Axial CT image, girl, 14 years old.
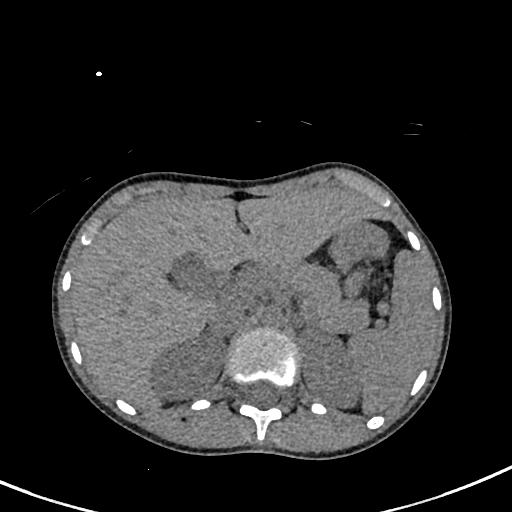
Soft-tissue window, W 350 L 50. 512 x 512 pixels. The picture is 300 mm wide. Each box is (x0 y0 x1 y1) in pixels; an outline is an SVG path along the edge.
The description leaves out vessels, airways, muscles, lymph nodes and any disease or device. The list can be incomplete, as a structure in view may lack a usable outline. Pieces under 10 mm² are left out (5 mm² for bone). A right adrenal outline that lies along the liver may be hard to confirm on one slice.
On this slice:
[{"structure": "liver", "location": ["outline M320 186H336L367 198L383 208L391 218L356 219L304 257L268 261L247 259L226 271L215 269L197 249L179 251L167 267L169 282L183 292L214 303L199 334L166 347L151 362L149 382L161 407L152 412H141L105 392L94 382L78 346L72 312V284L81 256L110 221L130 206L151 199L232 198L235 221L244 233L250 234V228L238 213L241 200L284 198Z"]},
{"structure": "right kidney", "location": ["outline M201 336L221 338L226 345L225 357L215 382L201 394L187 400L167 402L160 399L150 378L155 359L168 348Z"]},
{"structure": "gallbladder", "location": ["(170 251 223 298)"]},
{"structure": "spinal canal", "location": ["(247 380 278 409)"]},
{"structure": "pancreas", "location": ["outline M281 261L309 262L334 273L344 300L350 302L364 299L368 302L370 317L366 327L357 332L338 333L310 325L283 286L261 283L256 277L255 271L258 266Z"]},
{"structure": "left kidney", "location": ["outline M304 330L331 334L341 342L359 387L358 398L353 406L338 408L328 405L319 400L308 388L304 378L299 339V334Z"]},
{"structure": "stomach", "location": ["(330 221 389 272)"]},
{"structure": "small intestine", "location": ["(343 263 368 298)"]},
{"structure": "spleen", "location": ["outline M406 248L419 261L429 287L433 316L431 340L421 368L403 395L386 409L365 413L361 405V385L348 341L365 330L389 329L395 258L399 250Z"]},
{"structure": "bones", "location": ["(62 272 70 290)", "(71 343 81 362)", "(117 400 135 414)", "(192 400 209 409)", "outline M290 357L293 359L295 369L294 374L292 376V382L289 385H280L268 378H257L253 380L244 381L236 377L237 374L247 377L259 371L264 373L268 371H274L281 377L285 373L286 368V365L283 362Z", "outline M243 405H249L261 411H266L275 408L281 412V416L278 419H272L268 422L265 428L263 438L259 439L257 433L258 429L255 420L252 417L244 415L240 412V408Z", "(312 403 325 414)", "(367 416 383 428)", "(408 232 419 249)", "(411 371 426 394)", "(433 288 441 309)"]},
{"structure": "skin surface", "location": ["outline M324 162L352 164L388 186L425 233L443 267L451 300L449 343L439 377L417 411L391 435L367 449L344 457L312 460L268 453L196 455L174 451L129 431L97 408L79 389L64 365L52 321V282L58 258L71 231L92 204L122 180L148 172H181L250 180Z"]}]